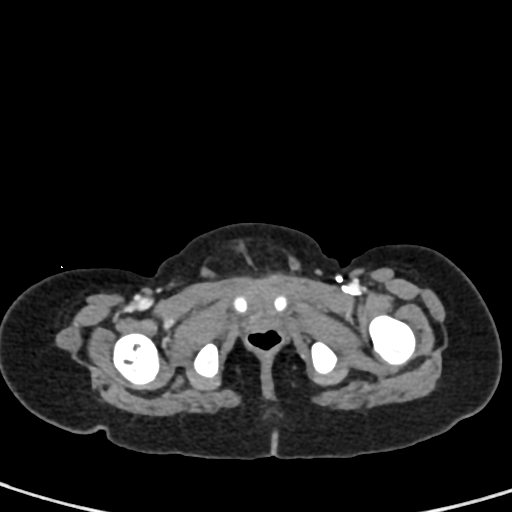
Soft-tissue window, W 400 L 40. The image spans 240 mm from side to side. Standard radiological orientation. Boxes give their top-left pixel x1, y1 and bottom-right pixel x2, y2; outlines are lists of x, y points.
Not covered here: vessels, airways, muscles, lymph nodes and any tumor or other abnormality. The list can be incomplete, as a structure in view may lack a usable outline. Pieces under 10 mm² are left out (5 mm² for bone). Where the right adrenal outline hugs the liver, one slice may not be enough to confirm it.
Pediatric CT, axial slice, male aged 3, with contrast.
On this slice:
- Right proximal femur: x1=114 y1=334 x2=158 y2=384; 4.0 cm²
- Rectum: x1=244 y1=327 x2=284 y2=354; 1.8 cm²
- Prostate: x1=252 y1=314 x2=269 y2=325
- Left proximal femur: x1=369 y1=316 x2=414 y2=363; 3.6 cm²
- Other bones: x1=194 y1=344 x2=218 y2=377; x1=235 y1=298 x2=246 y2=311; x1=274 y1=297 x2=285 y2=310; x1=312 y1=342 x2=336 y2=373
- Skin surface: outline [238, 223, 266, 223, 297, 230, 339, 259, 349, 259, 372, 248, 395, 244, 422, 246, 445, 256, 475, 286, 498, 333, 501, 370, 489, 400, 477, 412, 447, 431, 394, 451, 341, 459, 232, 461, 141, 453, 120, 447, 100, 436, 66, 431, 33, 414, 1, 382, 1, 312, 27, 288, 44, 278, 74, 269, 115, 268, 149, 272, 198, 236]